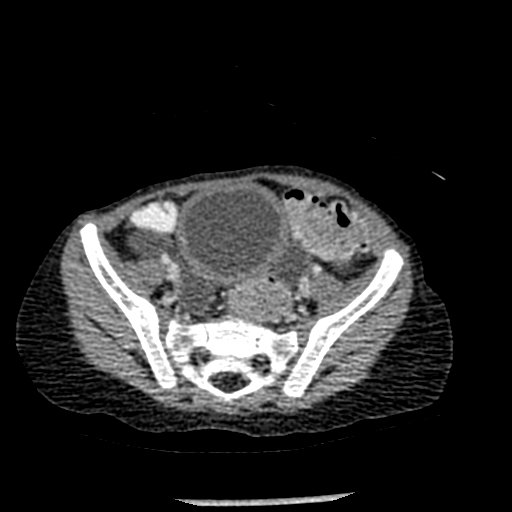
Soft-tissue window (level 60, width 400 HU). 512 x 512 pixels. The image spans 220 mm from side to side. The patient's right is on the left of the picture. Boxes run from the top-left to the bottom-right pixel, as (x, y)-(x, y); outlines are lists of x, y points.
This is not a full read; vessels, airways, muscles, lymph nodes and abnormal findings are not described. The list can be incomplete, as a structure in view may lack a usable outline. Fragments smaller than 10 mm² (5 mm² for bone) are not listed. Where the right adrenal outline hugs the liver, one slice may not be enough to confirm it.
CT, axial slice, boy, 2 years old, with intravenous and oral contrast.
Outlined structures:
The small intestine is at (128, 197)-(179, 234); outline (286, 188) (296, 188) (302, 190) (309, 194) (319, 197) (329, 203) (329, 205) (326, 207) (317, 207) (308, 211) (298, 223) (293, 234) (290, 232) (287, 220) (287, 212) (282, 198) (282, 193). The urinary bladder is at outline (247, 182) (263, 185) (277, 195) (285, 212) (287, 241) (269, 268) (234, 285) (221, 285) (192, 267) (180, 251) (176, 230) (182, 204) (200, 190). Large intestine at (226, 272)-(292, 322); outline (334, 199) (343, 200) (352, 206) (365, 219) (369, 231) (369, 250) (365, 253) (356, 253) (341, 262) (319, 257) (299, 246) (294, 240) (295, 232) (304, 218) (314, 210) (329, 208). The skeleton is at outline (88, 223) (96, 227) (103, 254) (117, 276) (136, 295) (144, 298) (153, 306) (158, 318) (158, 337) (175, 378) (173, 386) (165, 388) (159, 383) (128, 318) (96, 277) (86, 255) (80, 233); outline (172, 320) (186, 326) (241, 320) (278, 335) (293, 331) (296, 333) (298, 348) (289, 356) (285, 368) (280, 372) (272, 370) (272, 361) (264, 352) (246, 358) (235, 356) (236, 360) (242, 360) (251, 368) (252, 373) (261, 378) (272, 375) (273, 381) (255, 391) (225, 400) (199, 387) (182, 373) (182, 367) (187, 365) (201, 378) (202, 368) (219, 357) (205, 346) (195, 345) (187, 360) (176, 361) (172, 349) (166, 345) (168, 327) with a hole (230, 369) (243, 371) (252, 381) (231, 394) (225, 394) (207, 381) (212, 372); outline (389, 249) (394, 250) (403, 262) (390, 286) (331, 344) (302, 394) (299, 396) (286, 394) (283, 390) (285, 382) (306, 347) (312, 328) (321, 318) (346, 307) (370, 284) (380, 268) (384, 253). Outer skin contour: outline (268, 164) (302, 166) (342, 180) (386, 212) (409, 236) (429, 282) (445, 306) (451, 325) (452, 362) (441, 394) (429, 405) (408, 413) (332, 431) (280, 437) (253, 437) (215, 430) (147, 432) (110, 417) (70, 411) (50, 401) (34, 382) (22, 358) (16, 338) (16, 322) (23, 297) (38, 266) (64, 228) (87, 211) (157, 182) (203, 172).